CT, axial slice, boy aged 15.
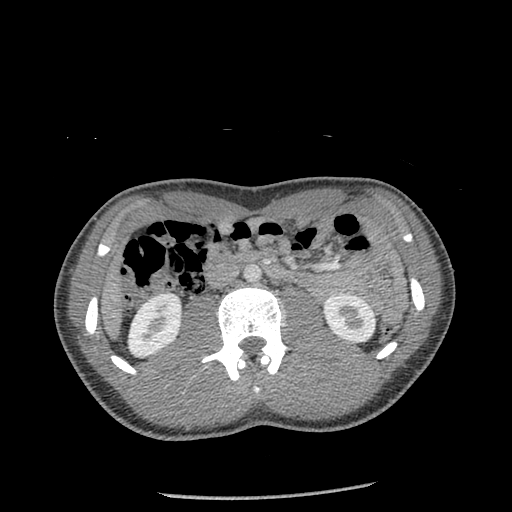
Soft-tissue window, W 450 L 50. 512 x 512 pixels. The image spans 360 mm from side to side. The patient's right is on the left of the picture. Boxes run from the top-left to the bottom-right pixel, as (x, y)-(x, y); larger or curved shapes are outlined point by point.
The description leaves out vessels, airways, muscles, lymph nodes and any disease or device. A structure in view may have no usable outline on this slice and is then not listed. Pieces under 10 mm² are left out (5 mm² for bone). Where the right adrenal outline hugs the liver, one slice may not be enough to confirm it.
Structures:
The spinal canal is at (240, 336)-(264, 352). Liver at (100, 243)-(123, 339); 7.0 cm². The duodenum is at (207, 250)-(258, 263); (265, 262)-(296, 281); 4.9 cm². Small intestine: outline (313, 215) (325, 217) (330, 224) (329, 237) (314, 257) (295, 257) (277, 248) (211, 249) (204, 255) (207, 289) (196, 295) (180, 291) (170, 245) (150, 231) (154, 222) (166, 219) (238, 222) (256, 216) (294, 218); outline (362, 217) (373, 221) (384, 231) (401, 261) (407, 288) (407, 308) (402, 321) (379, 315) (365, 298) (348, 291) (334, 291) (319, 303) (306, 289) (295, 283) (299, 272) (324, 273) (338, 270) (350, 257) (367, 254) (373, 246); 59.0 cm². The large intestine is at outline (137, 235) (151, 236) (166, 244) (173, 265) (175, 289) (154, 293) (130, 315) (125, 316) (122, 305) (121, 266) (127, 242); (332, 212)-(369, 253); (378, 320)-(399, 343); 23.1 cm². Right kidney at outline (163, 293) (174, 293) (180, 299) (181, 322) (179, 331) (173, 340) (156, 352) (146, 357) (135, 357) (131, 354) (127, 344) (131, 322) (136, 312) (145, 302); 12.9 cm². The left kidney is at (323, 293)-(376, 342); 10.1 cm². Bones at (86, 299)-(97, 332); (98, 244)-(108, 255); outline (113, 356) (116, 356) (126, 362) (133, 368) (134, 372) (129, 373) (119, 368) (113, 362); outline (241, 288) (259, 288) (275, 296) (282, 315) (279, 329) (284, 350) (277, 370) (271, 373) (268, 366) (261, 361) (265, 340) (256, 335) (243, 338) (238, 345) (245, 364) (238, 370) (237, 379) (233, 380) (219, 360) (204, 361) (204, 358) (222, 348) (224, 344) (218, 321) (218, 308) (229, 293); (378, 342)-(396, 357); (404, 234)-(411, 240); (411, 280)-(424, 309). The skin surface is at outline (313, 176) (360, 177) (385, 182) (410, 198) (439, 235) (453, 270) (455, 301) (447, 331) (427, 367) (382, 413) (353, 427) (335, 431) (298, 431) (258, 425) (218, 437) (168, 441) (142, 435) (117, 421) (93, 397) (77, 374) (60, 341) (54, 318) (56, 281) (71, 245) (85, 224) (116, 194) (149, 182) (198, 178) (240, 186) (261, 186).